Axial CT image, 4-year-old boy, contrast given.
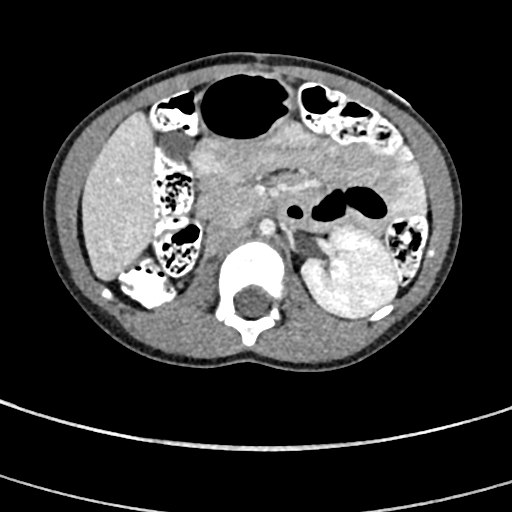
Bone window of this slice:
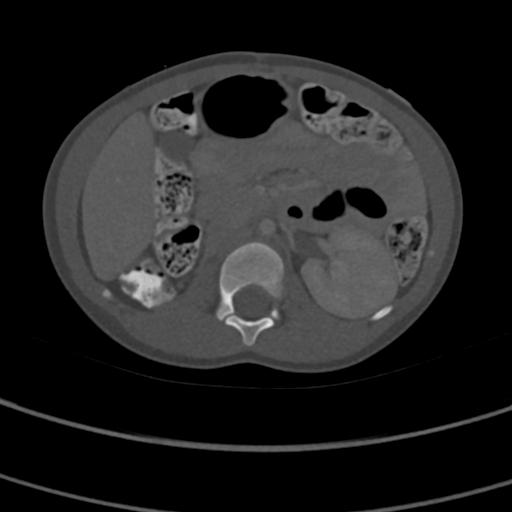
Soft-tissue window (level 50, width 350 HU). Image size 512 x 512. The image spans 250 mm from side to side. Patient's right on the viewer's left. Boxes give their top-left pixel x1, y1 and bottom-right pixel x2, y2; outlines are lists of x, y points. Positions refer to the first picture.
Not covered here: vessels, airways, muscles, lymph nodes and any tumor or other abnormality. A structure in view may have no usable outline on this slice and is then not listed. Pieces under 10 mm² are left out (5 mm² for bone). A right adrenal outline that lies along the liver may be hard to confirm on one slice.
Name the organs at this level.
Liver, large intestine, gallbladder, small intestine, stomach, duodenum, pancreas, spinal canal and left kidney.
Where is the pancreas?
At x1=222 y1=186 x2=261 y2=217; 2.2 cm².
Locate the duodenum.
At x1=205 y1=214 x2=226 y2=253; 1.5 cm².
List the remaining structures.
Liver: outline [138, 112, 146, 117, 153, 135, 150, 180, 153, 234, 114, 277, 102, 279, 92, 267, 85, 239, 84, 187, 107, 140, 127, 118]; 21.2 cm²
Large intestine: outline [156, 145, 168, 158, 186, 162, 193, 173, 195, 194, 189, 214, 199, 222, 201, 237, 194, 267, 179, 278, 168, 277, 176, 296, 148, 309, 125, 294, 117, 278, 139, 256, 155, 256, 152, 247, 155, 235, 152, 170]; x1=149 y1=90 x2=199 y2=136; outline [307, 82, 339, 90, 381, 114, 400, 132, 413, 159, 404, 162, 379, 153, 364, 141, 343, 145, 327, 135, 313, 132, 301, 121, 298, 114, 298, 88]; x1=386 y1=215 x2=428 y2=286; 37.3 cm²
Gallbladder: x1=161 y1=132 x2=189 y2=159; 1.6 cm²
Small intestine: outline [290, 119, 313, 135, 327, 138, 344, 148, 361, 143, 379, 156, 396, 162, 409, 165, 415, 161, 423, 183, 426, 212, 393, 216, 379, 236, 349, 221, 339, 221, 324, 233, 296, 229, 280, 220, 278, 208, 288, 200, 316, 195, 324, 188, 324, 183, 308, 169, 282, 167, 270, 171, 253, 184, 242, 183, 226, 189, 219, 199, 220, 211, 209, 219, 199, 218, 196, 215, 198, 180, 189, 158, 196, 144, 203, 138, 234, 145, 256, 144]; 35.3 cm²
Stomach: outline [240, 72, 259, 72, 280, 78, 294, 90, 295, 106, 272, 132, 259, 140, 235, 142, 216, 139, 200, 125, 198, 101, 210, 82]; 13.2 cm²
Spinal canal: x1=235 y1=286 x2=269 y2=316
Left kidney: outline [344, 223, 359, 226, 376, 236, 385, 247, 397, 275, 397, 290, 393, 300, 359, 318, 343, 317, 322, 308, 301, 274, 304, 263, 324, 269, 330, 266, 338, 256, 330, 240, 330, 230]; 14.6 cm²
Bones: outline [244, 244, 270, 247, 278, 254, 283, 264, 279, 296, 275, 297, 262, 286, 250, 283, 232, 297, 234, 314, 246, 321, 258, 320, 269, 316, 274, 308, 277, 310, 278, 317, 273, 320, 274, 324, 262, 330, 251, 345, 243, 342, 242, 335, 237, 329, 227, 325, 216, 316, 221, 301, 219, 279, 222, 265, 230, 253]; x1=371 y1=305 x2=392 y2=320
Skin surface: outline [228, 52, 310, 58, 339, 66, 383, 86, 403, 98, 427, 121, 442, 140, 455, 167, 461, 192, 461, 228, 455, 256, 444, 282, 427, 307, 403, 332, 352, 365, 329, 371, 304, 372, 254, 363, 184, 367, 150, 359, 125, 347, 101, 329, 70, 294, 52, 262, 44, 230, 44, 189, 52, 162, 71, 131, 99, 105, 128, 86, 172, 66]